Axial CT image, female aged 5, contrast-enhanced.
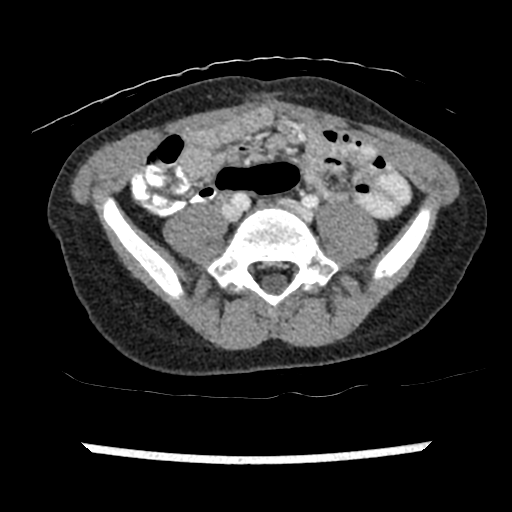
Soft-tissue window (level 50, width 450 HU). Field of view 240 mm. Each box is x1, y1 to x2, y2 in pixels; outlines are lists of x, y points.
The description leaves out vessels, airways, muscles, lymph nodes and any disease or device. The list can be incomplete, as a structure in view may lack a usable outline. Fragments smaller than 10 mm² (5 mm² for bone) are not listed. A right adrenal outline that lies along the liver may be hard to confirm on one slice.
Structures:
[{"structure": "small intestine", "location": ["outline [261, 106, 273, 110, 273, 119, 245, 136, 251, 147, 246, 156, 223, 162, 215, 169, 212, 186, 217, 194, 212, 200, 191, 203, 168, 217, 155, 215, 133, 200, 130, 178, 164, 136, 211, 126]", "x1=264 y1=133 x2=288 y2=150", "outline [306, 122, 340, 128, 378, 148, 411, 186, 412, 198, 407, 207, 394, 219, 379, 220, 352, 201, 327, 201, 310, 191, 304, 183, 302, 162, 306, 141, 303, 124]"], "area": "about 33.4 cm² on this slice"},
{"structure": "large intestine", "location": ["outline [266, 160, 296, 163, 302, 173, 299, 186, 284, 195, 271, 197, 255, 197, 242, 192, 220, 191, 214, 187, 214, 175, 223, 164]"], "area": "about 6.1 cm² on this slice"},
{"structure": "skeleton", "location": ["outline [108, 199, 114, 202, 121, 216, 134, 232, 174, 271, 181, 288, 181, 293, 177, 297, 170, 295, 156, 282, 127, 250, 107, 223, 103, 216, 103, 207]", "outline [271, 208, 289, 212, 302, 221, 323, 255, 338, 268, 324, 284, 315, 282, 305, 289, 302, 283, 275, 305, 245, 286, 237, 289, 232, 282, 222, 286, 208, 271, 210, 265, 223, 255, 244, 220, 258, 210] with a hole [257, 260, 289, 260, 299, 266, 299, 271, 288, 287, 280, 295, 274, 296, 265, 293, 247, 271, 247, 266]", "outline [425, 209, 429, 211, 428, 225, 417, 247, 395, 272, 389, 276, 383, 275, 376, 278, 375, 271, 379, 262, 400, 240, 420, 212]"]},
{"structure": "outer skin contour", "location": ["outline [225, 75, 262, 78, 314, 75, 336, 81, 435, 138, 465, 166, 483, 198, 485, 231, 454, 293, 422, 329, 385, 350, 337, 363, 199, 377, 171, 375, 143, 367, 117, 351, 95, 329, 74, 292, 48, 220, 49, 199, 60, 170, 82, 142, 145, 102, 180, 85]"]}]